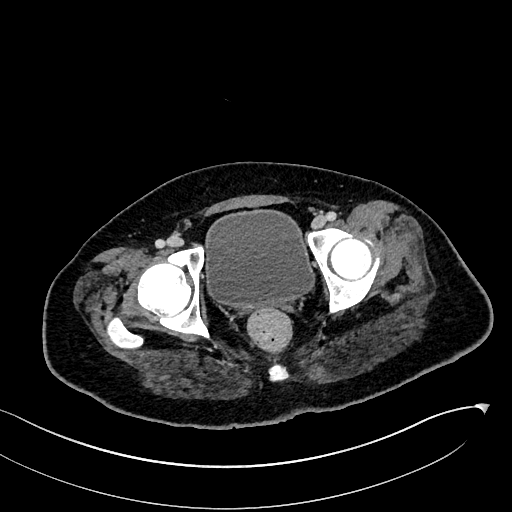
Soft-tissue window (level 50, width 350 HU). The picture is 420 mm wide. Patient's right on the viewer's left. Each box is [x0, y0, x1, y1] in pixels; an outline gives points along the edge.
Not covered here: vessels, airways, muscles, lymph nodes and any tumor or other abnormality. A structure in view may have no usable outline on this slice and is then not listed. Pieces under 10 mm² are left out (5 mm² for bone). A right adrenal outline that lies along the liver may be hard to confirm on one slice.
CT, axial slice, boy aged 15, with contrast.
Outlined structures:
[{"structure": "right femoral head", "location": ["outline 116,317 120,319 130,333 140,336 143,339 143,342 140,346 135,348 122,348 114,343 107,332 107,325", "outline 161,263 168,263 178,267 183,272 190,288 189,298 184,307 170,316 157,315 142,306 138,301 138,282 140,278 147,269"], "area": "about 19.6 cm² on this slice"},
{"structure": "urinary bladder", "location": ["outline 258,209 279,210 296,222 314,276 313,287 297,297 262,305 239,307 220,303 212,297 206,284 206,233 222,216"], "area": "about 60.4 cm² on this slice"},
{"structure": "rectum", "location": ["outline 266,307 282,311 289,317 291,322 291,338 286,347 278,353 264,351 258,347 248,335 247,323 250,315 255,310"], "area": "about 11.3 cm² on this slice"},
{"structure": "left femoral head", "location": ["outline 349,238 356,239 364,243 368,247 371,255 371,264 369,268 362,276 356,279 350,279 340,275 334,269 331,262 331,254 335,246"], "area": "about 8.9 cm² on this slice"},
{"structure": "other bones", "location": ["outline 195,247 201,247 203,249 204,259 198,274 198,305 199,316 207,329 207,337 199,334 176,331 162,325 159,321 162,317 170,317 182,310 186,310 191,303 194,296 194,281 188,266 186,264 177,266 170,263 167,259 173,253", "outline 274,366 278,366 283,371 285,376 274,379 270,373 271,369", "outline 328,228 336,228 346,232 350,236 339,242 337,241 327,253 326,258 328,269 342,280 351,282 364,277 371,270 376,259 379,259 373,281 365,295 353,305 334,312 330,311 330,291 328,285 307,240 310,233"]},
{"structure": "outer skin contour", "location": ["outline 232,162 280,162 324,168 377,182 410,200 441,228 485,291 493,314 486,338 458,359 371,399 331,411 310,411 259,427 196,429 149,421 110,409 57,378 44,357 42,320 46,296 58,273 98,229 150,191 183,174"]}]